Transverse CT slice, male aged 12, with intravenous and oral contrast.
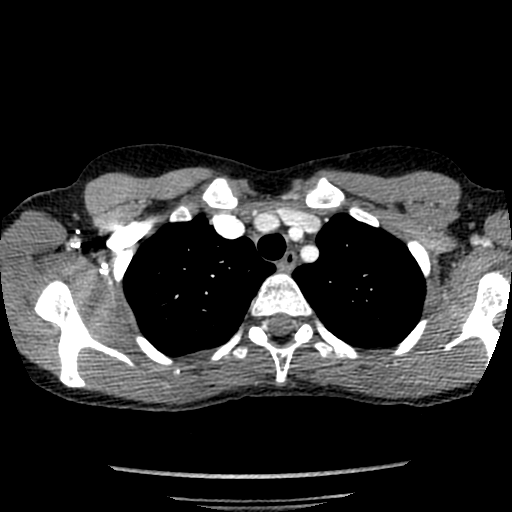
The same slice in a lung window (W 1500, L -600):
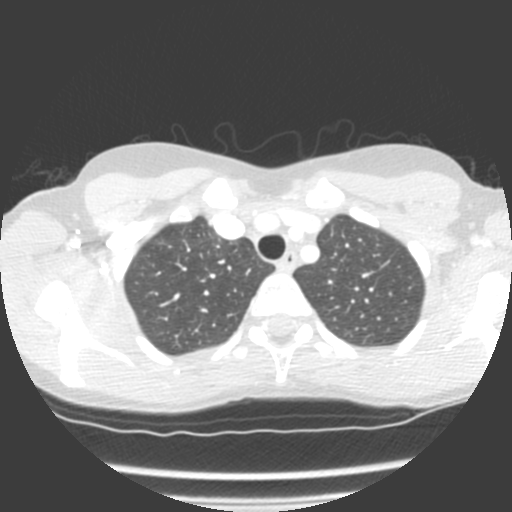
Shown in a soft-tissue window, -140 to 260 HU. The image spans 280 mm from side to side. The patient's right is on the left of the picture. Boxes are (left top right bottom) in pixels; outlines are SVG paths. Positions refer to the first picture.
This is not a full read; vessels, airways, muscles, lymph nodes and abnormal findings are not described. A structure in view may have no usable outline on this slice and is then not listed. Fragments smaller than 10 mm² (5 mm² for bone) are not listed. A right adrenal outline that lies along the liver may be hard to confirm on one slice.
Outlined structures:
Right lung: outline M197 216H202L215 233L226 240L249 239L259 257L272 264L274 269L263 279L239 325L225 341L170 355L156 347L142 331L126 297L124 276L140 247L160 229L168 224L189 222Z. The vertebral canal is at (268 314 292 335). Esophagus: (280 250 297 270). Left lung at outline M338 214H346L400 242L421 273L424 292L419 316L409 332L396 343L361 346L334 334L294 278L297 268L313 264L320 257L316 238Z. Bone: outline M55 281H60L67 286L77 312L90 336L102 345L123 354L129 359L131 365L95 348L82 347L78 352L76 362L78 374L84 385L69 386L60 379L61 362L58 344L61 330L58 325L44 319L35 310L43 290Z; outline M130 253L132 254L131 258L121 278L118 281L114 277L113 272L114 259L116 255Z; outline M139 336L144 338L157 351L169 359L171 362L168 364H162L149 357L137 342L136 339Z; (170 206 190 220); (203 178 237 209); outline M238 334L239 339L226 354L216 360L212 359L214 354L221 347L228 343Z; (234 349 246 357); outline M304 324H307L311 328V337L307 341L301 343L294 348L283 381H277V370L272 354L265 346L257 344L249 337L250 328H261L266 335V341L270 345L277 349H284L296 342L294 338L295 334Z; (252 274 310 315); (306 178 343 208); outline M318 324H320L328 332L352 348L356 356L352 358L348 357L345 354L343 356H338L332 346L331 350L325 356H323L315 345L319 342L328 346L330 344L321 335L318 330Z; (350 208 378 226); outline M423 320L426 321L425 326L416 342L406 352L402 354H396L395 352L400 344Z; outline M411 241H416L424 248L427 253L429 260V271L427 274L424 273L408 247V243Z; outline M493 272L499 273L507 281L508 291L505 307L492 320L491 324L498 332V335L490 357L487 355L485 344L477 336H470L449 349H446V345L457 338L462 332V326L476 300L479 281L486 274Z. Body surface (skin): outline M137 144L182 146L262 168H279L375 146H415L446 156L471 179L497 192L510 211V303L493 352L473 389L457 402L431 407L374 405L330 397H250L187 411L149 412L75 403L42 388L32 378L20 355L1 301V220L28 197L67 184L101 154Z.